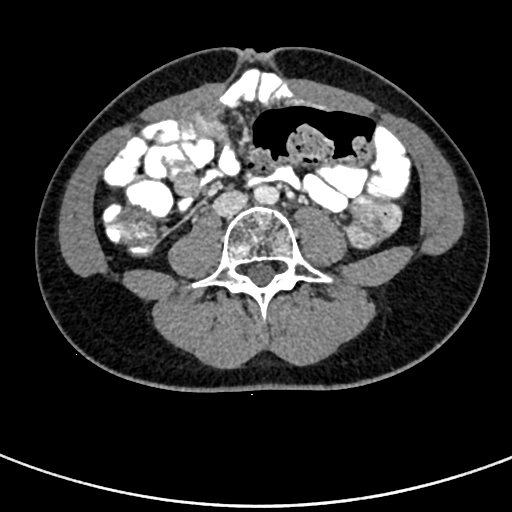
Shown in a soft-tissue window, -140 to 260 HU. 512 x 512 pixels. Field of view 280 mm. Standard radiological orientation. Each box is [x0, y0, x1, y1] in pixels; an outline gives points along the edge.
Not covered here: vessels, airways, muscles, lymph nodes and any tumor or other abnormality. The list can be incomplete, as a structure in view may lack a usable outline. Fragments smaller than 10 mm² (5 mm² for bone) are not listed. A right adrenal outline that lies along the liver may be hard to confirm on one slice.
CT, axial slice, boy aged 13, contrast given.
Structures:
Small intestine at outline 249,68 279,75 299,98 325,107 277,103 256,109 248,119 242,157 242,166 248,174 268,176 284,165 300,168 368,167 377,153 375,131 382,125 397,137 411,160 413,178 406,193 394,201 362,191 347,202 344,210 332,213 284,183 268,182 247,190 239,186 233,174 229,174 203,185 190,206 179,212 173,188 162,179 139,177 112,190 104,186 102,171 138,130 151,122 182,116 201,108 223,93. Large intestine at outline 146,179 158,180 166,184 173,195 173,205 165,218 163,231 155,250 149,256 137,259 126,254 107,237 103,228 102,211 113,202 123,202 125,200 123,192 129,185; outline 286,104 323,110 345,109 371,116 377,122 373,131 373,157 366,165 336,163 308,167 283,163 268,174 250,173 244,159 253,116 264,108; [344, 193, 402, 250]. The skeleton is at outline 257,206 280,213 294,234 301,257 331,279 302,279 297,280 291,289 279,289 270,298 264,318 257,300 246,292 234,293 224,285 215,283 192,286 218,269 224,236 230,223 243,211 with a hole 273,258 285,261 288,269 277,274 265,287 256,286 246,276 234,271 239,263. Outer skin contour at outline 222,46 256,51 305,46 358,62 416,100 449,135 469,163 487,209 487,270 477,300 465,320 422,361 385,379 346,389 231,390 221,393 173,391 130,381 95,365 79,353 56,326 40,291 34,259 38,214 56,167 88,123 133,82 181,56.